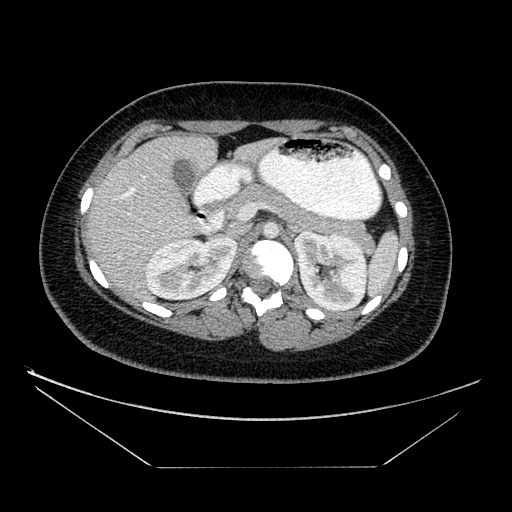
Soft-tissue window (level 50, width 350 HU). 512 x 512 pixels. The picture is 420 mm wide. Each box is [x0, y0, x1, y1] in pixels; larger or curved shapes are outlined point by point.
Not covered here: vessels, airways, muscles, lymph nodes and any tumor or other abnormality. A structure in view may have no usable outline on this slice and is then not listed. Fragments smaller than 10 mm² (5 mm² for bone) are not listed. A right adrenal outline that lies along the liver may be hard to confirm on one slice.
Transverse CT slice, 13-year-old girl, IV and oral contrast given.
Anatomy:
- Spinal canal: outline 259,279 268,280 270,282 270,288 266,294 258,294 254,292 251,287 252,281
- Liver: outline 170,135 213,138 217,142 217,157 200,175 187,158 179,158 172,163 171,176 187,200 189,213 199,233 167,241 148,256 143,278 154,299 144,301 125,294 101,270 90,249 88,220 94,194 109,171 149,141; outline 278,137 281,139 264,151 253,162 238,159 233,155 234,150 240,146 264,139; 84.4 cm²
- Gallbladder: outline 177,160 186,160 191,165 197,176 197,179 188,195 185,195 180,190 174,179 173,165; 4.2 cm²
- Spleen: outline 389,229 392,229 395,232 397,238 395,261 387,282 380,292 372,297 368,294 368,269 382,235; 8.9 cm²
- Stomach: outline 302,137 339,140 357,148 367,157 382,194 380,207 372,217 357,221 321,217 302,209 260,182 249,183 217,203 206,206 195,203 195,185 215,164 230,159 253,165 278,143; 66.4 cm²
- Pancreas: outline 253,184 269,190 310,216 337,222 361,222 375,243 373,252 371,254 367,253 355,239 347,235 333,232 323,233 289,225 267,201 262,199 245,201 231,219 226,217 226,204 244,188; 16.9 cm²
- Duodenum: outline 221,203 224,205 223,226 214,233 204,233 198,226 195,217 196,211 202,207 209,207; 4.8 cm²
- Right kidney: outline 224,237 235,241 236,250 226,274 213,288 195,297 184,299 161,297 150,289 145,279 146,264 159,248 182,239 207,242; 29.3 cm²
- Left kidney: outline 304,232 314,232 322,236 344,236 356,242 361,248 365,262 365,283 362,296 356,305 345,310 329,310 315,302 308,294 301,280 294,245 296,238; 30.3 cm²
- Bones: outline 89,188 92,191 92,197 87,209 82,211 82,197; outline 91,261 93,261 96,264 103,274 108,283 107,287 102,285 92,274 90,269; outline 144,302 154,303 169,310 171,313 168,316 161,316 155,314 148,311 143,306; outline 221,287 225,289 226,294 221,299 214,301 211,300 210,298 212,294; outline 245,288 249,288 261,300 269,299 273,294 279,292 281,294 282,302 279,306 269,308 261,315 258,315 256,313 255,307 251,303 247,302 243,297 243,292; outline 262,240 270,240 279,243 288,251 291,256 293,268 289,278 285,283 281,284 275,281 268,274 264,273 264,266 258,263 258,256 252,251 252,248 257,242; outline 309,308 318,309 324,316 317,320 310,317 306,313 306,311; outline 377,296 381,297 379,303 367,313 362,313 365,306; [379, 164, 390, 179]; [395, 202, 406, 216]; outline 403,247 405,248 407,253 407,260 403,269 399,270 397,259 399,251
- Skin surface: outline 215,80 301,82 343,90 382,112 417,152 445,205 452,253 451,275 441,321 431,341 415,357 382,373 307,385 237,385 178,379 128,367 90,349 59,317 44,291 38,244 48,200 66,163 90,133 133,100 170,86